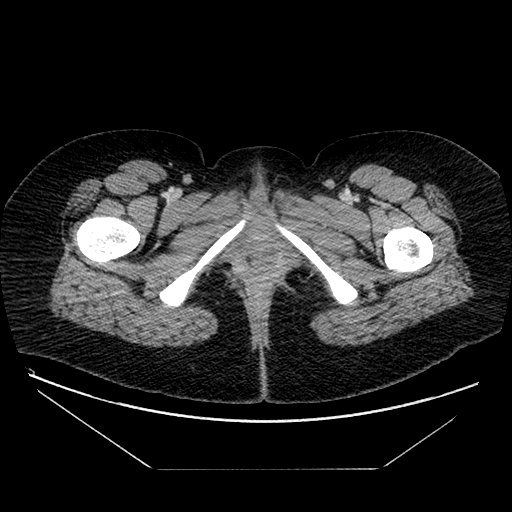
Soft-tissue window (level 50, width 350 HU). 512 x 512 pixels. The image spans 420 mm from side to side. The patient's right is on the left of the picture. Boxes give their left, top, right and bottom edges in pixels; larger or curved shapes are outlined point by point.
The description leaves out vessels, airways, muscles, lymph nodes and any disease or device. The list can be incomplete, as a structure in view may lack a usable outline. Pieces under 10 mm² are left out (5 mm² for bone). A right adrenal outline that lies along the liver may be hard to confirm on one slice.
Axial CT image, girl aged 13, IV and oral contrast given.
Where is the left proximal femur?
At left=384, top=228, right=432, bottom=272.
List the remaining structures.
Right proximal femur: left=77, top=218, right=139, bottom=261
Other bones: outline (243, 220) (243, 226) (241, 229) (196, 272) (183, 300) (176, 306) (170, 306) (165, 303) (160, 297) (160, 293) (178, 277) (190, 270) (221, 236); outline (280, 228) (284, 228) (291, 232) (309, 246) (328, 267) (345, 280) (356, 291) (356, 296) (347, 303) (341, 303) (333, 294) (328, 281) (318, 267) (282, 233)
Skin surface: outline (130, 128) (162, 130) (183, 136) (194, 142) (210, 162) (232, 150) (250, 146) (282, 148) (309, 161) (333, 142) (386, 130) (426, 132) (458, 144) (493, 169) (509, 216) (510, 289) (498, 331) (485, 341) (461, 349) (402, 383) (349, 399) (311, 404) (256, 403) (240, 406) (179, 399) (120, 387) (60, 363) (25, 355) (14, 338) (1, 291) (1, 220) (6, 204) (24, 177) (55, 149) (89, 134)